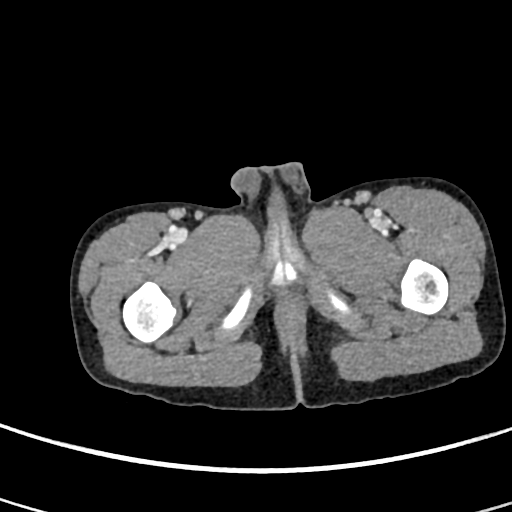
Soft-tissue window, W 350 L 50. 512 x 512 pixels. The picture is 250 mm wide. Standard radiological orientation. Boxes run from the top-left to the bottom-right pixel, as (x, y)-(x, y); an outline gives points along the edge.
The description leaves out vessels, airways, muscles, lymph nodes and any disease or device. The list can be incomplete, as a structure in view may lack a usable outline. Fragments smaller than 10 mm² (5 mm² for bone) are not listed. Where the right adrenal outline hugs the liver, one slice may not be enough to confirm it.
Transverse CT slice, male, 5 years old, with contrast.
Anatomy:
- Right proximal femur: (122, 281)-(176, 342)
- Gonads (testes): (231, 167)-(261, 200); (279, 163)-(300, 184)
- Left proximal femur: (401, 259)-(448, 313)
- Other bones: outline (247, 290) (249, 290) (250, 296) (243, 316) (234, 326) (229, 328) (224, 327) (224, 320); (331, 296)-(346, 310)
- Skin surface: outline (289, 160) (303, 163) (302, 171) (309, 185) (322, 195) (364, 182) (404, 176) (429, 176) (460, 188) (475, 203) (485, 221) (499, 272) (507, 312) (507, 333) (495, 360) (474, 375) (421, 393) (353, 405) (285, 411) (186, 407) (124, 393) (98, 382) (82, 363) (70, 313) (72, 261) (78, 243) (90, 225) (113, 210) (144, 202) (218, 206) (231, 197) (229, 178) (239, 167) (284, 165)